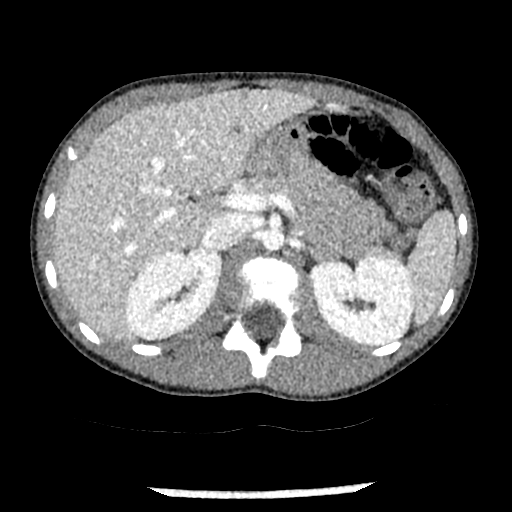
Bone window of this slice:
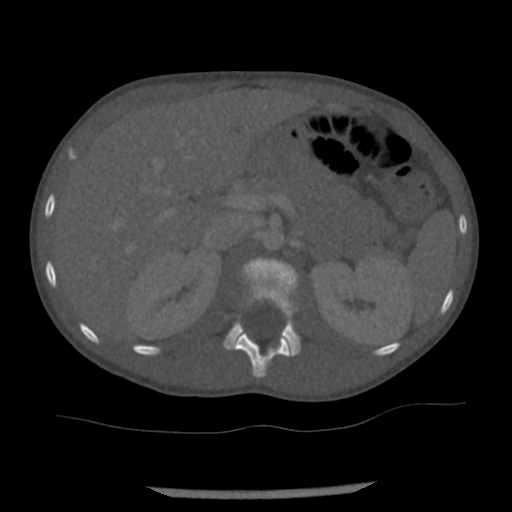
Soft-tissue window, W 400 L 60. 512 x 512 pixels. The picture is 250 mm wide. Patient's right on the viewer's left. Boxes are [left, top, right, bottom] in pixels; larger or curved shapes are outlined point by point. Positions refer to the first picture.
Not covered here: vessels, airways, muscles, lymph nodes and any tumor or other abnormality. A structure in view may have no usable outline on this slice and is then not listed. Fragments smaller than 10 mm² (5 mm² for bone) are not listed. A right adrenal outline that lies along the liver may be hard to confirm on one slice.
Transverse CT slice, 8-year-old girl, contrast-enhanced.
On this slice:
| Structure | Location |
|---|---|
| Spinal canal | outline 259,305 271,306 278,310 283,317 284,323 281,331 271,339 257,339 252,337 244,328 242,322 244,315 251,308 |
| Liver | outline 236,89 290,92 311,98 317,104 284,119 250,144 240,173 227,187 224,208 208,221 196,243 160,253 140,267 124,299 124,320 133,338 117,339 100,333 69,302 56,266 55,225 62,191 71,171 106,127 135,110 |
| Spleen | outline 442,210 449,210 452,213 455,225 456,251 453,269 432,314 427,320 415,326 413,320 415,290 407,262 416,247 422,226 431,216 |
| Stomach | outline 296,116 298,116 302,120 307,129 305,149 294,148 291,149 284,157 281,157 271,149 263,147 252,147 253,143 260,137 280,124 |
| Pancreas | outline 279,175 282,175 287,183 286,193 274,191 268,194 257,194 246,192 231,192 228,190 230,186 238,178 243,180 254,178 273,178; [364, 246, 405, 262] |
| Duodenum | outline 255,149 268,150 276,154 282,163 279,171 273,175 268,176 254,176 243,178 242,174 245,168 247,156 250,151 |
| Small intestine | outline 314,109 319,112 361,111 380,121 381,152 373,161 380,180 370,173 362,179 381,196 401,228 385,245 371,245 353,261 316,260 295,207 288,199 289,184 283,173 284,160 293,151 307,149 309,129 302,116 |
| Large intestine | outline 384,126 397,130 410,141 413,148 410,161 431,178 443,200 423,221 413,244 405,251 395,249 389,243 403,226 382,196 382,175 375,164 383,151 |
| Right kidney | outline 180,249 212,250 220,256 222,264 217,288 206,310 186,328 163,339 144,339 128,325 128,293 148,262 |
| Left kidney | outline 368,256 388,257 401,263 409,274 414,298 408,330 398,339 377,346 356,343 333,329 316,306 310,280 310,271 317,264 344,262 353,268 |
| Bones | [44, 193, 56, 218]; [45, 260, 56, 287]; [79, 322, 100, 343]; [132, 344, 160, 355]; outline 257,257 281,260 289,264 298,275 295,293 290,294 289,299 298,308 291,315 291,319 301,345 296,355 288,357 275,355 266,368 266,374 259,378 252,374 251,362 244,351 227,350 223,346 226,335 238,320 248,337 257,344 262,355 267,353 268,348 275,348 279,343 281,331 287,320 285,314 266,298 262,301 255,299 251,303 246,301 252,296 249,292 250,285 240,274 244,264; [373, 341, 400, 356]; [439, 289, 453, 314]; [458, 214, 467, 234] |
| Skin surface | outline 234,71 318,74 346,80 389,96 408,107 428,126 451,154 465,178 477,222 477,259 467,297 452,324 426,352 367,390 321,401 285,399 259,393 218,396 164,393 112,373 87,358 61,333 44,306 32,268 31,217 44,171 69,130 97,101 131,82 170,74 |